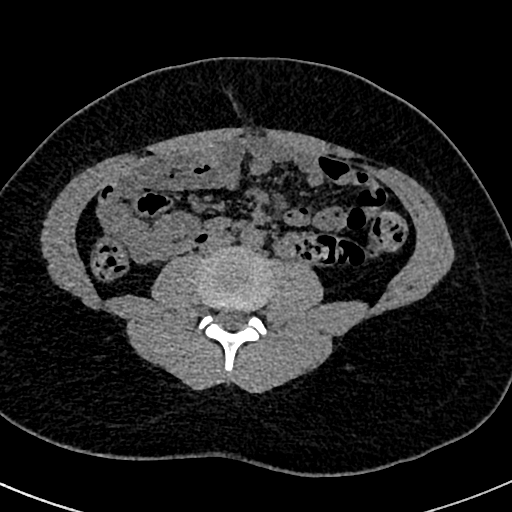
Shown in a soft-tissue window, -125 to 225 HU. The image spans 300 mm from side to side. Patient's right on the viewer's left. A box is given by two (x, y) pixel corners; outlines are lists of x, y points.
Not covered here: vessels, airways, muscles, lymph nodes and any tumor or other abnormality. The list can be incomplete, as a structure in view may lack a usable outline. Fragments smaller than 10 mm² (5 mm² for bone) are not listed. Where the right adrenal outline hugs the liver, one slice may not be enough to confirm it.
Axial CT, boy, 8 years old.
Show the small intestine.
Outline (241, 135) (268, 137) (342, 160) (373, 176) (387, 192) (387, 200) (360, 230) (324, 230) (275, 221) (260, 228) (245, 227) (228, 244) (206, 241) (195, 249) (149, 263) (135, 261) (119, 239) (102, 229) (94, 209) (105, 185) (152, 158) (223, 143); about 81.0 cm² on this slice.
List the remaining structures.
Large intestine: (90, 236)-(129, 282); outline (384, 211) (398, 212) (405, 219) (409, 227) (408, 236) (398, 249) (380, 253) (359, 266) (319, 267) (283, 258) (273, 249) (274, 241) (278, 237) (294, 231) (337, 234) (364, 246) (372, 218); about 19.6 cm² on this slice
Skeleton: (199, 316)-(212, 328); outline (253, 317) (257, 318) (261, 322) (265, 329) (265, 333) (262, 334) (258, 332) (257, 339) (242, 342) (235, 351) (231, 369) (227, 370) (225, 368) (224, 347) (217, 339) (208, 336) (205, 331) (210, 325) (215, 324) (225, 332) (230, 334) (236, 334) (250, 327) (251, 326) (248, 323)
Outer skin contour: outline (223, 56) (308, 60) (362, 76) (404, 99) (432, 120) (478, 176) (510, 229) (511, 385) (492, 414) (468, 435) (417, 459) (379, 471) (341, 477) (304, 477) (218, 457) (136, 461) (86, 455) (43, 441) (1, 418) (1, 184) (62, 122) (117, 86) (159, 68)